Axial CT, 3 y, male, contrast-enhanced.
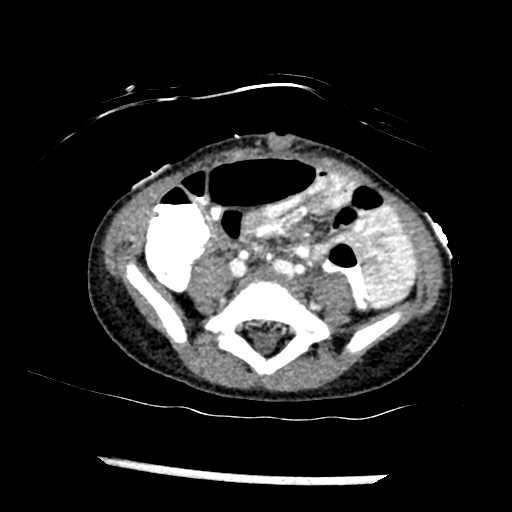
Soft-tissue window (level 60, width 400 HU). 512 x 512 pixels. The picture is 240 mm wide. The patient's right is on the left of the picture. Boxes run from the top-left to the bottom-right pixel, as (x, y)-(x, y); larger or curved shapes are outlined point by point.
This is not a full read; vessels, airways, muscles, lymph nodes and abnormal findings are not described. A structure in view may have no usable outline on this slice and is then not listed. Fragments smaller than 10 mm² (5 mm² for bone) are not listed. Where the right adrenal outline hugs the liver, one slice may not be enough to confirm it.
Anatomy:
| Label | Position |
|---|---|
| Large intestine | outline (257, 156) (299, 158) (314, 165) (319, 174) (306, 189) (291, 198) (245, 210) (238, 241) (222, 231) (216, 218) (208, 228) (210, 239) (207, 246) (192, 264) (186, 289) (181, 293) (165, 286) (150, 271) (144, 255) (150, 211) (156, 199) (178, 179) (194, 170) (205, 168) (208, 173) (216, 164); outline (341, 242) (350, 243) (357, 252) (363, 283) (372, 304) (372, 309) (367, 315) (360, 314) (356, 309) (350, 283) (347, 276) (343, 272) (325, 273) (321, 270) (321, 263) (327, 252) (333, 245) |
| Small intestine | outline (323, 161) (371, 184) (403, 220) (415, 248) (417, 271) (413, 286) (397, 304) (374, 308) (358, 250) (347, 240) (332, 243) (318, 264) (296, 256) (285, 237) (276, 238) (260, 256) (244, 246) (234, 250) (209, 247) (213, 237) (210, 227) (215, 222) (228, 239) (239, 242) (247, 211) (301, 195) (319, 177) (317, 164) |
| Bones | outline (129, 264) (133, 264) (151, 286) (172, 307) (184, 328) (186, 335) (185, 341) (181, 343) (177, 342) (169, 335) (153, 306) (132, 285) (126, 276) (126, 270); outline (259, 281) (275, 283) (287, 290) (322, 321) (329, 331) (327, 337) (312, 342) (305, 351) (269, 374) (259, 374) (245, 360) (222, 349) (218, 344) (218, 337) (222, 333) (205, 327) (242, 290) with a hole (253, 318) (287, 323) (295, 330) (296, 335) (281, 352) (266, 361) (234, 332) (237, 324); outline (390, 316) (395, 316) (393, 321) (376, 335) (366, 346) (355, 352) (349, 350) (347, 346) (353, 338) (355, 338) (364, 330) (386, 320) |
| Skin surface | outline (261, 133) (300, 136) (346, 152) (407, 196) (441, 229) (451, 258) (451, 299) (447, 318) (427, 353) (391, 383) (350, 397) (317, 401) (262, 402) (222, 397) (195, 389) (138, 363) (112, 340) (99, 322) (88, 291) (88, 258) (94, 234) (114, 203) (152, 172) (207, 145) (235, 136) |